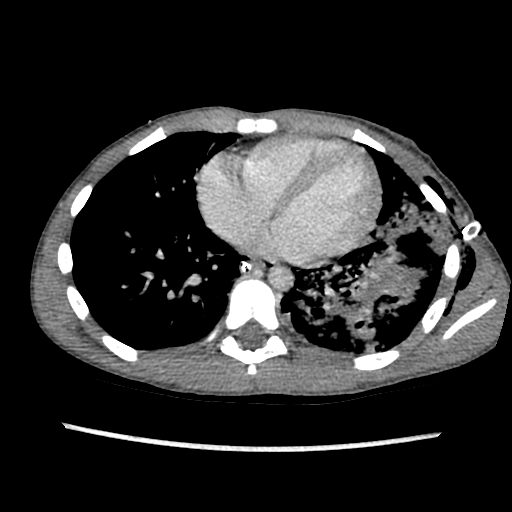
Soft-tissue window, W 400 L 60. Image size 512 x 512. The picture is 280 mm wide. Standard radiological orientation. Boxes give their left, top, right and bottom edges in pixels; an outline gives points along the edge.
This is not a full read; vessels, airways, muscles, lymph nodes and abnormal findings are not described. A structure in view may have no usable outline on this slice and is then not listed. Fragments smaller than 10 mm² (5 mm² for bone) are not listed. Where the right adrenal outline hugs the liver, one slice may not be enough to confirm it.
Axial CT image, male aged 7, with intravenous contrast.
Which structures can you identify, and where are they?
The spinal canal is at outline (251, 324) (259, 326) (263, 332) (263, 339) (261, 343) (258, 346) (252, 348) (244, 345) (240, 339) (240, 333) (243, 328). Right lung: outline (199, 131) (237, 135) (233, 143) (195, 170) (193, 180) (197, 208) (203, 222) (243, 257) (238, 266) (239, 274) (227, 293) (223, 314) (206, 335) (184, 345) (136, 349) (112, 336) (94, 319) (76, 287) (70, 248) (72, 226) (95, 185) (122, 160) (172, 134) with a hole (144, 271) (154, 274) (145, 289) (145, 278) (141, 274) with a hole (192, 273) (198, 273) (202, 282) (186, 287) (179, 298) (168, 299) (167, 292) (172, 289) (177, 293); 76.5 cm². Left lung at outline (367, 147) (393, 157) (417, 182) (433, 208) (429, 233) (445, 258) (437, 294) (404, 341) (385, 351) (369, 348) (358, 355) (342, 354) (308, 345) (299, 339) (280, 310) (280, 300) (292, 284) (293, 267) (319, 267) (367, 240) (381, 204) (380, 183) with a hole (388, 249) (397, 254) (400, 264) (415, 280) (410, 296) (403, 299) (382, 295) (375, 300) (370, 316) (355, 323) (325, 308) (327, 290) (348, 301) (353, 284) (368, 263); 44.9 cm². Heart at outline (294, 132) (333, 136) (358, 146) (371, 159) (381, 189) (377, 218) (357, 245) (329, 259) (304, 264) (264, 259) (232, 245) (208, 225) (197, 197) (200, 172) (218, 152) (241, 142); 58.2 cm². Esophagus at left=237, top=260, right=255, bottom=275. The bones are at outline (62, 244) (66, 244) (69, 247) (71, 253) (72, 265) (71, 268) (66, 272) (63, 272) (60, 269) (57, 261) (57, 253) (59, 247); outline (69, 287) (74, 288) (78, 292) (87, 307) (88, 311) (83, 319) (78, 317) (69, 302) (67, 297) (67, 289); left=71, top=186, right=91, bottom=215; outline (104, 336) (109, 336) (133, 349) (135, 351) (136, 358) (133, 361) (126, 360) (114, 353) (103, 342); outline (160, 127) (163, 130) (165, 137) (135, 153) (130, 153) (130, 150) (139, 141) (141, 141); left=209, top=330, right=217, bottom=339; outline (228, 336) (231, 337) (238, 344) (238, 347) (240, 349) (250, 351) (255, 351) (258, 348) (262, 348) (267, 344) (267, 341) (272, 336) (277, 336) (285, 346) (286, 351) (284, 353) (268, 357) (258, 363) (255, 362) (253, 364) (256, 372) (250, 374) (248, 373) (248, 368) (250, 365) (248, 363) (244, 363) (222, 351) (220, 347) (223, 344) (222, 341); outline (249, 279) (257, 279) (271, 290) (276, 300) (274, 312) (278, 322) (278, 325) (274, 329) (268, 329) (252, 316) (236, 328) (229, 328) (227, 326) (226, 318) (230, 312) (232, 292) (240, 282); outline (242, 119) (272, 120) (275, 123) (275, 128) (268, 132) (261, 132) (256, 130) (249, 132) (238, 130) (238, 123); left=352, top=129, right=384, bottom=151; outline (391, 350) (397, 352) (398, 355) (394, 360) (383, 367) (373, 370) (361, 370) (356, 367) (356, 360) (361, 356); left=420, top=184, right=445, bottom=212; outline (442, 298) (445, 299) (443, 311) (435, 325) (427, 332) (425, 331) (422, 323) (423, 317) (429, 308) (436, 301); outline (492, 299) (495, 300) (495, 303) (479, 317) (463, 325) (450, 337) (443, 337) (445, 332) (463, 315); outline (452, 245) (454, 245) (458, 251) (459, 267) (456, 274) (451, 277) (444, 271) (444, 265) (447, 251). The skin surface is at outline (208, 106) (249, 111) (301, 108) (348, 114) (399, 132) (418, 145) (470, 207) (510, 270) (510, 300) (490, 349) (455, 369) (349, 395) (223, 397) (167, 391) (124, 379) (80, 361) (55, 344) (38, 324) (30, 300) (34, 253) (55, 205) (90, 161) (119, 138) (161, 116).